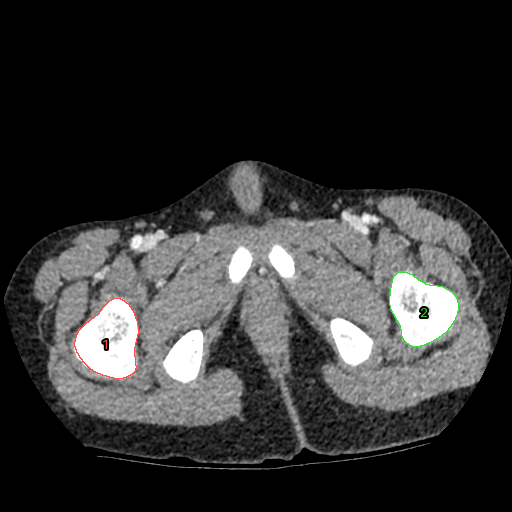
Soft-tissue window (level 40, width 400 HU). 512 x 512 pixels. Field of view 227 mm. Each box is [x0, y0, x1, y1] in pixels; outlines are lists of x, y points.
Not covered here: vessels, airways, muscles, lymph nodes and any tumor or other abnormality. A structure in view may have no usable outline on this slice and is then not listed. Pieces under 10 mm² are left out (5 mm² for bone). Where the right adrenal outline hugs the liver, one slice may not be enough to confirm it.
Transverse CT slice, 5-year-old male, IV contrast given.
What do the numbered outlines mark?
1: upper right femur
2: upper left femur
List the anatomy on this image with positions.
| Structure | Location |
|---|---|
| Upper right femur | outline 113,298 120,298 129,304 138,325 134,348 136,368 132,374 123,378 113,378 93,371 82,361 74,346 78,330 |
| Upper left femur | outline 397,272 412,274 426,284 443,286 452,291 457,298 458,311 455,320 445,333 429,343 411,346 401,336 400,326 389,305 391,282 |
| Remaining bones | [163, 330, 203, 382]; [229, 247, 252, 282]; [269, 245, 294, 277]; [330, 318, 372, 365] |
| Body surface (skin) | outline 239,162 266,163 331,187 423,188 442,192 472,208 510,249 507,298 510,303 489,358 464,402 436,433 414,443 366,453 306,454 256,464 212,464 136,457 98,449 72,432 50,406 26,367 4,306 5,290 26,253 40,240 62,228 133,216 163,207 |